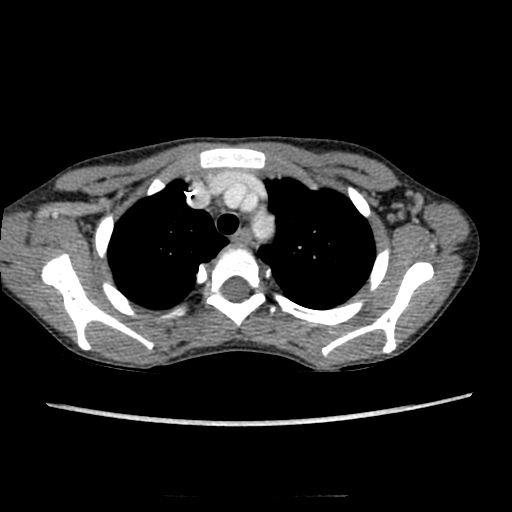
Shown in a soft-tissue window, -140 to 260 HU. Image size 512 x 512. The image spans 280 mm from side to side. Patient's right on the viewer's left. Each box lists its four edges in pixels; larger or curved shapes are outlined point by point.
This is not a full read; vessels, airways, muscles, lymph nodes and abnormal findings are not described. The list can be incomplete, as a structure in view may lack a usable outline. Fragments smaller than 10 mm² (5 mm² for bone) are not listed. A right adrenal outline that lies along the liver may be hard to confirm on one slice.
Axial CT, 8 y, boy, with intravenous and oral contrast.
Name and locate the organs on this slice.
Spinal canal: outline (233, 276) (240, 276) (244, 278) (249, 284) (249, 294) (241, 302) (229, 300) (220, 291) (224, 283). Right lung at outline (176, 180) (185, 185) (182, 190) (185, 204) (192, 210) (206, 212) (215, 230) (227, 242) (208, 261) (197, 265) (193, 286) (183, 298) (174, 305) (157, 309) (132, 300) (120, 290) (108, 259) (108, 247) (116, 225) (131, 208). The left lung is at outline (284, 179) (294, 180) (314, 192) (331, 190) (340, 194) (364, 218) (371, 231) (375, 255) (366, 279) (352, 295) (332, 307) (315, 309) (286, 296) (271, 266) (258, 254) (263, 246) (273, 249) (277, 241) (278, 225) (276, 215) (268, 206) (266, 183). The esophagus is at left=231, top=228, right=250, bottom=246. Skeleton: outline (63, 254) (67, 254) (86, 298) (100, 311) (151, 342) (153, 345) (150, 349) (137, 338) (99, 320) (90, 320) (84, 327) (84, 337) (90, 347) (84, 349) (78, 344) (77, 330) (63, 304) (62, 294) (57, 288) (47, 284) (42, 279) (42, 270) (47, 263); outline (108, 218) (111, 218) (113, 222) (113, 227) (105, 250) (100, 255) (96, 249) (95, 236) (99, 225) (105, 219); outline (106, 283) (116, 289) (125, 298) (127, 305) (132, 311) (131, 314) (123, 313) (113, 305) (104, 291) (104, 285); left=148, top=179, right=163, bottom=194; left=197, top=265, right=206, bottom=282; outline (217, 148) (249, 149) (261, 152) (265, 157) (264, 164) (262, 167) (253, 168) (236, 166) (203, 167) (200, 163) (200, 154) (202, 152); outline (218, 293) (221, 297) (232, 303) (244, 302) (257, 293) (261, 293) (264, 297) (264, 300) (251, 311) (239, 324) (237, 324) (226, 314) (207, 302) (207, 299) (211, 295) (215, 295); outline (239, 249) (247, 252) (257, 265) (257, 276) (259, 279) (258, 284) (256, 286) (253, 286) (242, 276) (232, 275) (221, 284) (217, 291) (212, 290) (212, 272) (216, 268) (218, 262) (225, 254) (230, 251); outline (276, 296) (286, 298) (304, 308) (320, 311) (331, 310) (354, 303) (358, 303) (360, 305) (357, 311) (351, 317) (337, 324) (327, 325) (309, 322) (305, 319) (295, 316) (292, 313) (284, 311) (276, 299); outline (419, 262) (428, 263) (432, 267) (433, 275) (413, 291) (408, 304) (398, 316) (393, 331) (395, 347) (392, 350) (389, 352) (383, 350) (387, 341) (386, 331) (383, 328) (376, 328) (346, 340) (332, 348) (325, 355) (322, 352) (322, 349) (333, 341) (353, 331) (370, 326) (380, 318) (392, 306) (406, 272) (414, 264); left=348, top=188, right=369, bottom=215; outline (385, 251) (388, 253) (386, 271) (377, 287) (373, 288) (371, 275) (374, 263) (378, 255). Outer skin contour at outline (246, 136) (325, 138) (363, 146) (449, 198) (468, 214) (479, 240) (473, 270) (440, 317) (401, 355) (378, 365) (336, 371) (317, 371) (282, 357) (244, 351) (207, 355) (141, 371) (117, 369) (87, 361) (65, 348) (1, 291) (1, 214) (14, 201) (62, 170) (95, 156) (175, 139).